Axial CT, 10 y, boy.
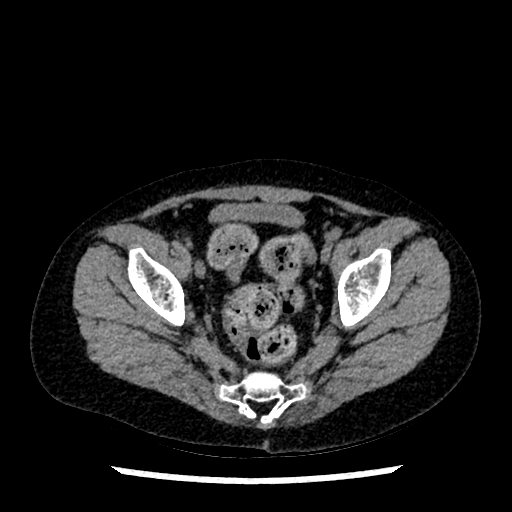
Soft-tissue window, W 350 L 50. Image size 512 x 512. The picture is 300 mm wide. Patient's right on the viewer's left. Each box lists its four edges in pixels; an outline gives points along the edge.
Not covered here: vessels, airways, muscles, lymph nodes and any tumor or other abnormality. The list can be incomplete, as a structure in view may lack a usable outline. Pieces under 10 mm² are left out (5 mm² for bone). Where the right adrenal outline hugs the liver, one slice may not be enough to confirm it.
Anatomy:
The large intestine is at left=206, top=222, right=259, bottom=284; outline (298, 231) (310, 236) (317, 253) (314, 262) (302, 267) (297, 279) (306, 294) (300, 310) (289, 315) (281, 314) (266, 328) (224, 321) (221, 309) (234, 289) (251, 283) (275, 281) (260, 264) (261, 246) (270, 238). The urinary bladder is at left=208, top=203, right=304, bottom=227. The rectum is at left=224, top=323, right=296, bottom=365. Bones: outline (136, 248) (141, 248) (152, 260) (166, 268) (178, 281) (184, 295) (184, 320) (182, 324) (173, 324) (160, 315) (134, 289) (129, 278) (128, 267) (130, 250); outline (255, 373) (272, 375) (284, 384) (292, 382) (295, 385) (301, 384) (305, 388) (304, 396) (292, 401) (277, 417) (274, 417) (266, 423) (263, 423) (261, 419) (271, 412) (280, 400) (278, 397) (273, 397) (267, 401) (247, 399) (247, 406) (255, 414) (252, 418) (241, 413) (238, 404) (220, 399) (218, 396) (218, 388) (221, 385) (225, 384) (231, 386) (233, 384) (239, 384) with a hole (280, 386) (288, 389) (295, 389) (297, 393) (292, 400) (288, 400) (279, 408) (278, 406) (283, 400) (283, 397) (279, 393); outline (379, 248) (387, 249) (390, 253) (390, 277) (387, 289) (365, 316) (354, 324) (346, 326) (340, 317) (337, 289) (342, 272) (350, 264) (369, 257). Skin surface: outline (258, 158) (310, 162) (384, 184) (429, 212) (454, 237) (473, 267) (481, 302) (477, 348) (455, 387) (427, 412) (369, 441) (307, 454) (276, 454) (182, 443) (144, 433) (54, 398) (43, 387) (34, 370) (30, 326) (44, 275) (68, 235) (109, 203) (146, 184) (185, 170).